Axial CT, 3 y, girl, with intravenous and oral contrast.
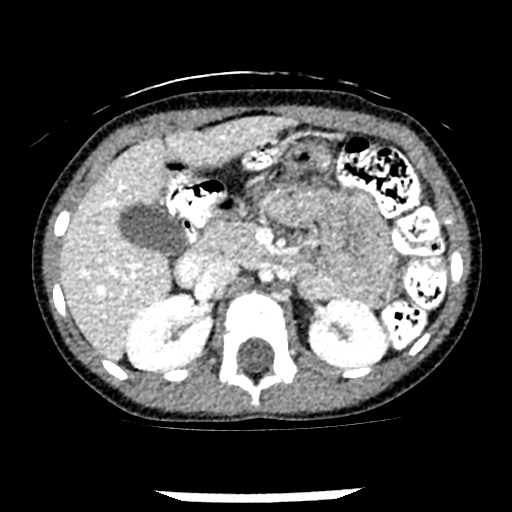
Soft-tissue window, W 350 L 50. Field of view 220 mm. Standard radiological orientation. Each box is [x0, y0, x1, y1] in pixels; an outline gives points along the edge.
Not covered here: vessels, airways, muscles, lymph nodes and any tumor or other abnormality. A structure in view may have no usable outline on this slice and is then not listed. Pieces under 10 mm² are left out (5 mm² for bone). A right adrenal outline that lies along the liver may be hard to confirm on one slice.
On this slice:
The liver is at outline 253,116 280,116 297,122 214,168 166,161 159,198 156,201 129,201 118,210 115,228 123,240 131,246 160,253 165,258 169,290 130,317 123,333 121,360 108,359 90,344 79,328 62,286 61,253 78,203 111,162 140,142 176,131 199,130. Gallbladder at outline 133,203 147,203 171,215 185,234 186,243 184,247 178,252 170,253 148,249 129,242 121,234 117,220 120,211. Stomach: outline 305,140 320,140 325,142 333,152 333,161 331,166 326,171 310,175 287,175 283,173 281,170 281,162 284,154 291,147. Pancreas: outline 221,221 254,222 254,238 259,245 254,248 239,250 212,249 208,239 209,235 216,224. The duodenum is at outline 224,196 240,198 245,203 246,213 238,220 220,219 215,223 207,235 207,244 212,251 235,252 262,249 271,255 299,254 314,264 315,275 309,279 301,279 292,271 274,262 237,258 212,259 206,264 191,288 180,287 172,275 172,265 204,234 205,227 212,217 212,207 215,201. Small intestine: outline 293,181 353,189 372,196 380,215 389,224 391,245 402,258 401,293 398,296 375,309 352,296 340,295 327,300 300,297 298,284 318,274 317,265 302,252 306,228 279,224 265,213 270,201. The large intestine is at outline 167,162 177,162 196,168 207,176 222,181 229,192 213,201 210,208 211,215 204,225 201,235 192,243 188,241 186,230 177,218 159,204 167,176; outline 271,137 277,137 279,140 279,160 269,167 260,171 254,173 245,172 242,168 240,160 241,157 249,150; outline 350,135 386,142 403,153 421,180 443,230 449,270 445,299 429,315 422,335 399,353 391,347 379,312 383,306 404,294 402,276 406,258 394,247 392,222 381,214 374,196 336,181 336,160. Right kidney: outline 183,293 190,294 197,307 212,319 207,339 198,356 191,363 166,372 148,372 134,366 128,356 125,341 131,320 151,304. Left kidney at outline 338,297 362,302 378,322 386,337 388,349 377,362 356,368 341,367 322,359 310,347 309,330 312,322 325,312 327,304 332,299. Skeleton at [53, 284, 65, 315]; [54, 211, 69, 235]; [103, 360, 127, 379]; [164, 369, 187, 381]; outline 253,292 273,300 281,309 287,335 287,350 296,368 290,382 282,380 262,388 256,404 252,403 252,395 247,390 220,379 224,335 229,331 225,325 226,314 235,299 with a hole 251,336 268,341 274,351 275,375 265,377 257,387 243,375 236,374 236,351 238,346; [344, 368, 369, 378]; [409, 334, 429, 354]; [451, 252, 462, 281]. The outer skin contour is at outline 251,86 342,89 403,110 429,130 457,170 477,216 481,238 481,275 472,313 453,348 427,376 398,397 365,413 318,421 231,423 176,423 132,415 107,401 76,374 59,352 45,325 32,280 32,243 41,208 75,153 97,128 114,115 178,92.